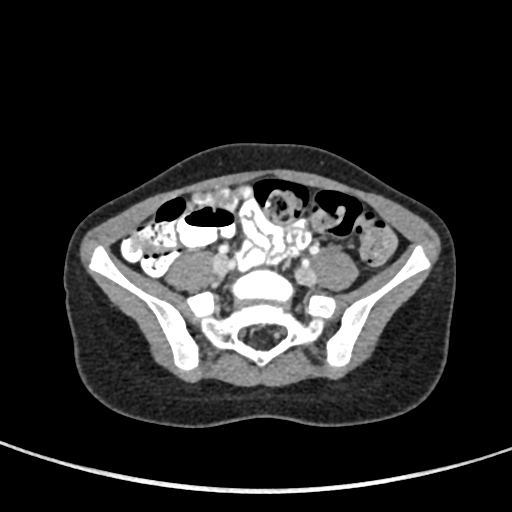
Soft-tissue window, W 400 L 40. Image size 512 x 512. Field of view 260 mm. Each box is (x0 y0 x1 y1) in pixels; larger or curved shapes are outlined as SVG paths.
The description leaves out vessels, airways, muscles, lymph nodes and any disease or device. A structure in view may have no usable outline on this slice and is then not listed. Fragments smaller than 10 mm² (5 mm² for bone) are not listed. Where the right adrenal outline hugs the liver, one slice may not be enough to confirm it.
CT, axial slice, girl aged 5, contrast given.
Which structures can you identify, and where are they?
| Label | Position |
|---|---|
| Small intestine | outline M241 186L249 188L253 201L273 225L286 227L304 218L307 220L312 236L299 255L288 256L276 264L238 271L236 252L244 242V233L237 220L231 237L221 236L211 243L195 247L186 245L180 239L176 226L194 208L193 194Z |
| Large intestine | outline M173 196H181L187 202V209L173 227L181 250L162 275L153 277L143 271L138 261L131 262L124 258L120 247L124 236L129 231L147 222L153 211Z; outline M266 177L301 182L312 191L331 188L357 196L369 211L378 215L393 230L397 239L394 251L384 263L374 266L362 258L355 233L340 240L334 239L312 227L307 211L290 224L272 222L255 201L251 189L254 181Z |
| Bones | outline M99 246L104 249L115 267L130 283L145 293L167 302L178 311L185 323L187 332L197 347V365L187 370L179 367L174 361L173 352L166 335L148 304L127 288L90 268L89 265L93 253Z; outline M204 292H209L213 296L214 306L213 311L206 317L219 322L243 308L269 305L281 308L284 314H289L304 328H308L313 321L320 320L321 330L314 339L290 345L260 365L233 348L218 347L207 336L202 328L203 319L194 313L187 302L189 298Z with a hole M259 322H275L284 325L287 328V337L267 352L256 351L237 339V332L241 327Z; (233 271 292 301); (309 296 335 317); outline M417 246L421 247L429 262V266L401 281L374 302L353 344L349 360L340 366L331 365L327 360V343L341 327L345 311L358 300L367 297L387 284L405 265Z |
| Skin surface | outline M232 143H290L329 151L422 203L442 220L451 236L455 253L451 334L441 377L419 405L391 419L351 427H319L261 418L212 427L178 428L121 415L99 402L85 387L74 360L64 301V264L76 228L100 206L185 158Z |